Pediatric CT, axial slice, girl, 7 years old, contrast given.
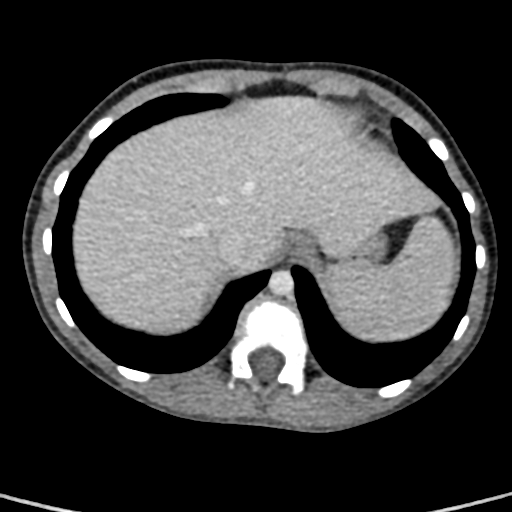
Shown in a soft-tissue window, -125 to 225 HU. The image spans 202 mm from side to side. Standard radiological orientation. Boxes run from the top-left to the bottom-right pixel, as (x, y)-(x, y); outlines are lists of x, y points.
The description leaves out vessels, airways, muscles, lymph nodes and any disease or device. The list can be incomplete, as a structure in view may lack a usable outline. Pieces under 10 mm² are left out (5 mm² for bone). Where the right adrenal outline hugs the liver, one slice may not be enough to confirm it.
Anatomy:
| Label | Position |
|---|---|
| Vertebral canal | (250, 348)-(282, 377) |
| Right lung | outline (173, 94) (213, 94) (225, 101) (222, 105) (172, 115) (138, 129) (116, 143) (99, 160) (81, 187) (69, 225) (71, 265) (79, 289) (95, 313) (108, 324) (149, 338) (173, 338) (201, 326) (233, 282) (260, 272) (268, 275) (265, 284) (241, 305) (231, 334) (210, 357) (181, 371) (144, 371) (115, 361) (74, 320) (60, 294) (52, 254) (52, 231) (64, 187) (94, 141) (133, 110) |
| Left lung | outline (396, 121) (408, 126) (423, 141) (442, 164) (460, 196) (469, 220) (475, 268) (465, 310) (452, 335) (435, 356) (408, 377) (384, 385) (353, 385) (329, 373) (314, 354) (298, 306) (294, 267) (302, 268) (311, 277) (336, 326) (352, 340) (367, 346) (402, 344) (433, 330) (452, 307) (462, 281) (464, 249) (458, 218) (450, 204) (403, 157) (394, 132) |
| Heart | (335, 104)-(391, 150) |
| Esophagus | (286, 230)-(316, 250) |
| Liver | outline (280, 96) (309, 98) (327, 105) (343, 134) (363, 148) (395, 157) (437, 199) (438, 206) (431, 211) (386, 222) (342, 257) (325, 254) (311, 232) (284, 226) (277, 252) (261, 263) (222, 271) (216, 277) (197, 319) (179, 331) (158, 333) (138, 329) (107, 316) (93, 302) (81, 282) (74, 249) (78, 208) (96, 170) (121, 144) (156, 126) (184, 117) (230, 112) (257, 100) |
| Spleen | outline (425, 216) (433, 216) (443, 223) (454, 249) (451, 288) (442, 311) (428, 327) (404, 339) (360, 339) (344, 324) (333, 303) (325, 278) (326, 266) (388, 264) (401, 252) (415, 224) |
| Stomach | outline (377, 232) (383, 232) (386, 235) (387, 240) (386, 252) (381, 260) (370, 264) (345, 263) (340, 261) |
| Bone | (43, 229)-(51, 253); (54, 171)-(67, 194); (56, 299)-(73, 326); (89, 118)-(111, 138); (118, 366)-(149, 381); outline (264, 302) (275, 303) (287, 308) (298, 320) (305, 345) (301, 368) (302, 388) (298, 392) (294, 392) (294, 387) (290, 383) (278, 380) (286, 357) (268, 342) (248, 352) (246, 357) (251, 371) (250, 377) (238, 377) (233, 374) (232, 352) (247, 335) (245, 326) (249, 314); (379, 380)-(409, 397); (430, 139)-(447, 159); (454, 316)-(468, 339); (462, 193)-(474, 212); (476, 245)-(484, 267) |
| Body surface (skin) | outline (204, 58) (267, 62) (323, 60) (380, 72) (416, 94) (441, 121) (457, 145) (477, 181) (491, 218) (497, 252) (495, 289) (487, 322) (471, 352) (446, 379) (406, 407) (363, 425) (325, 433) (186, 419) (149, 407) (109, 385) (73, 357) (44, 322) (30, 289) (22, 251) (26, 209) (42, 169) (70, 133) (126, 81) (158, 66) |